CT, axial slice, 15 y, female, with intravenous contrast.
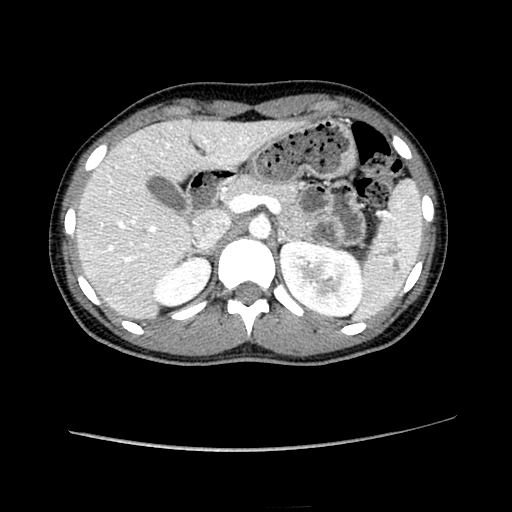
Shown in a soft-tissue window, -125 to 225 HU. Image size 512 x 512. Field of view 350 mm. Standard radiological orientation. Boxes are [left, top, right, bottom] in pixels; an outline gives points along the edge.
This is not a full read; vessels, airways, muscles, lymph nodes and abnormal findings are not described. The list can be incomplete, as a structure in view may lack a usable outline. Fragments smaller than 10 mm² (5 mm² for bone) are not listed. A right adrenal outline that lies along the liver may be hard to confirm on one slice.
Outlined structures:
- Vertebral canal: outline 246,281 255,283 259,289 259,295 257,299 252,303 242,302 236,296 236,290 238,286
- Liver: outline 182,119 309,122 269,139 237,165 201,167 182,182 161,172 151,172 143,177 142,185 147,195 187,224 190,243 182,257 153,285 151,296 158,307 157,314 150,318 129,317 112,308 84,272 76,237 78,207 90,176 121,140 148,126
- Gallbladder: outline 150,174 162,174 171,178 187,196 190,203 190,209 184,213 177,213 157,202 144,187 144,179
- Spleen: outline 405,179 414,182 420,201 421,231 415,259 400,288 382,308 366,317 354,319 352,316 363,293 364,262 380,225 388,214 390,195 395,186
- Stomach: outline 326,119 341,123 351,134 356,154 356,165 351,171 325,179 303,170 289,181 272,182 260,179 248,170 247,162 259,148 284,134
- Pancreas: outline 241,174 248,174 260,181 278,185 296,182 297,187 295,199 293,202 286,204 271,195 243,192 234,196 229,203 226,203 224,201 224,196 227,184
- Duodenum: outline 205,168 235,168 237,170 237,175 220,187 217,201 213,206 201,211 190,220 186,220 183,217 192,209 192,203 188,194 188,186 195,174
- Small bowel: outline 309,180 316,181 326,188 340,180 346,180 352,185 355,200 365,219 365,235 361,241 350,245 315,243 288,233 280,225 279,212 296,201 300,190
- Large bowel: outline 357,118 367,121 381,131 404,165 403,171 394,177 387,200 382,206 367,203 356,192 357,182 363,174 351,130 351,124
- Right adrenal: [186, 249, 211, 256]
- Left adrenal: [276, 228, 300, 243]
- Right kidney: outline 195,257 204,258 210,264 210,273 205,285 193,297 182,303 168,306 158,303 153,296 153,291 161,276 181,262
- Left kidney: outline 293,242 343,250 355,259 361,274 361,291 351,313 344,316 320,313 303,305 292,295 282,275 280,256 283,246
- Bone: outline 70,209 72,209 75,214 75,226 73,232 69,234 65,229 64,220 65,215; outline 80,276 84,278 91,286 99,302 97,304 90,300 82,291 78,282 78,278; outline 101,145 104,145 106,148 103,158 94,168 87,170 85,165 88,158 92,152; [122, 321, 143, 334]; outline 201,302 204,302 205,305 192,316 184,320 178,320 172,317 175,313; outline 239,239 258,241 270,251 274,262 274,275 266,288 251,280 242,281 234,287 228,288 219,278 218,264 221,253 228,244; outline 259,299 265,300 268,305 268,310 266,312 260,312 255,317 251,330 248,333 241,316 239,314 231,314 227,310 228,302 229,300 240,301 245,306 248,307; outline 280,285 303,310 303,313 301,315 296,315 291,312 277,299 274,294 274,290; outline 360,322 365,324 365,327 356,334 345,334 341,330 347,325; outline 395,136 405,143 410,151 411,157 403,157 397,151 393,144; outline 418,262 421,263 420,274 414,284 407,291 404,291 403,290 407,277; outline 425,195 431,200 433,206 433,214 430,220 427,220 422,213 421,201
- Body surface (skin): outline 281,80 324,80 360,90 396,117 427,154 445,202 447,248 437,285 418,320 387,347 334,363 306,366 249,361 172,365 129,355 93,338 68,309 54,279 48,251 54,199 72,157 95,132 124,109 164,88 190,82